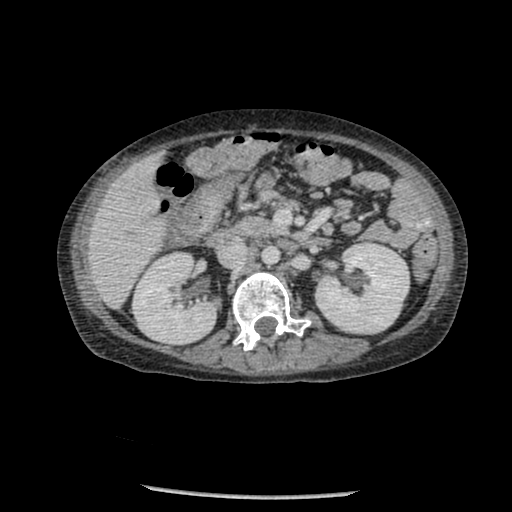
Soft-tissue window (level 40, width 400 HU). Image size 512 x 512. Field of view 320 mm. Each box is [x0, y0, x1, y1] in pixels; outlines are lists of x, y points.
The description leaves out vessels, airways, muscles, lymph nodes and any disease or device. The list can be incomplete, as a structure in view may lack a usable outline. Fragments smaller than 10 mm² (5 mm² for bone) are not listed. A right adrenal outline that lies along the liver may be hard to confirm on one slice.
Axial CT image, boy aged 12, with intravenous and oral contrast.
Outlined structures:
- Liver: outline 155,152 166,153 158,162 153,177 159,201 158,213 164,221 163,237 123,303 114,309 101,297 94,282 88,251 90,231 102,200 117,178; about 29.7 cm² on this slice
- Right kidney: outline 178,251 191,255 195,260 194,274 181,287 182,302 185,305 203,297 217,295 218,313 213,329 204,337 184,344 167,344 150,339 140,330 134,319 132,302 136,286 145,270 159,258; about 21.4 cm² on this slice
- Large intestine: outline 258,129 281,132 284,143 278,150 262,156 250,170 224,170 215,176 203,177 198,180 194,191 182,201 172,199 157,187 156,172 168,158 184,164 187,154 197,148 203,146 215,148 221,139 230,134; [293, 139, 353, 186]; [413, 232, 438, 284]; about 28.8 cm² on this slice
- Small intestine: outline 227,172 247,172 248,174 235,185 232,197 213,227 194,243 159,251 166,237 167,221 161,210 161,200 158,193 180,205 192,197 204,183; [251, 170, 274, 191]; outline 357,171 379,172 395,182 402,176 408,178 423,194 431,211 435,228 427,229 403,248 374,239 359,239 357,237 375,220 381,218 389,223 392,219 387,214 391,200 389,192 373,188 355,190 349,187 347,178; about 28.5 cm² on this slice
- Duodenum: outline 228,228 237,228 244,231 245,233 230,236 219,243 211,246 208,246 205,243 206,238 210,234; [302, 237, 332, 247]; about 2.3 cm² on this slice
- Pancreas: [236, 215, 289, 237]; about 2.9 cm² on this slice
- Spinal canal: [254, 316, 277, 335]
- Left kidney: outline 358,243 376,243 391,249 404,260 409,270 410,286 401,310 393,324 379,333 343,330 322,314 315,301 316,287 323,271 336,276 346,287 360,291 368,274 338,259 344,250; about 23.4 cm² on this slice
- Skeleton: outline 256,273 267,273 274,276 287,292 290,317 295,320 308,320 310,323 302,330 301,335 293,331 284,331 278,334 275,329 278,321 273,316 263,315 254,322 253,326 260,337 259,339 251,349 245,350 241,341 234,342 240,334 241,327 233,310 233,303 240,285
- Outer skin contour: outline 241,108 305,110 359,124 407,149 443,184 463,223 467,272 451,326 432,350 385,371 337,381 233,383 139,371 100,357 86,345 68,311 56,260 60,229 72,201 103,163 132,142 192,116